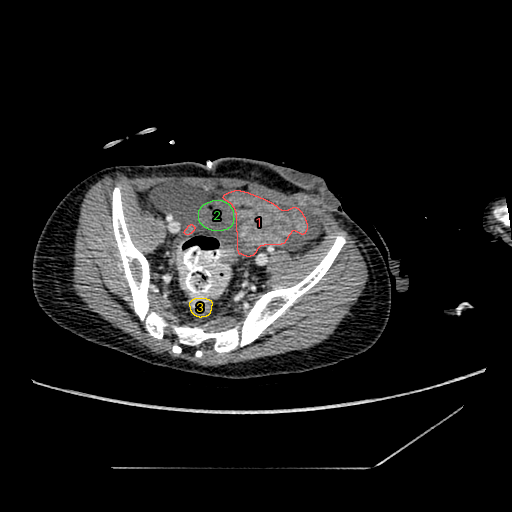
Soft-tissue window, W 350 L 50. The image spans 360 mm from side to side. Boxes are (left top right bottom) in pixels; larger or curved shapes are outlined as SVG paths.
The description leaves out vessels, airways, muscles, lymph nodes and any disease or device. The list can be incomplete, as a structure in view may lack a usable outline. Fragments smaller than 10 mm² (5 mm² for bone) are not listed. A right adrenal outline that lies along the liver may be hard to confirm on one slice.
Axial CT image, girl, 15 years old, IV contrast given.
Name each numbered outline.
1: small intestine
2: urinary bladder
3: rectum
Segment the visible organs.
Small intestine: (183 224 195 234); outline M234 190L248 192L263 198L282 210L292 207L298 208L307 223L305 233L301 234L293 230L284 243L261 245L250 256L239 254L237 250L236 213L232 205L222 197Z
Large intestine: outline M194 235H208L218 238L233 247L237 255L236 261L231 266V278L218 297L189 295L180 285L176 252L182 241Z
Urinary bladder: outline M212 200H222L228 203L232 208L234 219L232 225L227 229L211 230L204 227L199 222L198 210L203 204Z
Rectum: outline M194 298H206L211 300L212 305L210 313L208 315L199 317L191 312L189 302Z
Skeleton: outline M115 188H118L120 191L124 221L131 242L148 263L149 285L146 294L148 309L143 319L140 318L134 309L131 289L125 276L121 255L113 231L112 198Z; outline M153 312L165 324L162 327V336L160 338L154 337L147 328L146 318Z; (172 345 181 353); outline M176 327L197 328L201 329L204 333H218L235 329L237 331L238 337L237 345L228 351L218 352L215 349L217 341L215 337H209L203 339L198 343H195L190 336L181 337L176 332Z; (181 340 189 343); (196 351 201 356); outline M338 236L342 237L345 241L322 277L296 298L255 339L249 343L240 345L244 322L256 302L270 291L290 288L302 281L326 256Z; (499 208 506 211); (500 215 509 225)
Outer skin contour: outline M220 158L258 160L317 176L337 196L349 217L373 238L382 258L388 263L394 292L385 327L369 348L350 359L313 371L227 380L151 365L98 345L62 327L42 309L32 281L34 253L49 217L75 186L96 172L116 166L207 162Z; outline M495 200L501 201L506 206L509 212V239H497L491 236L484 227V212L487 206Z